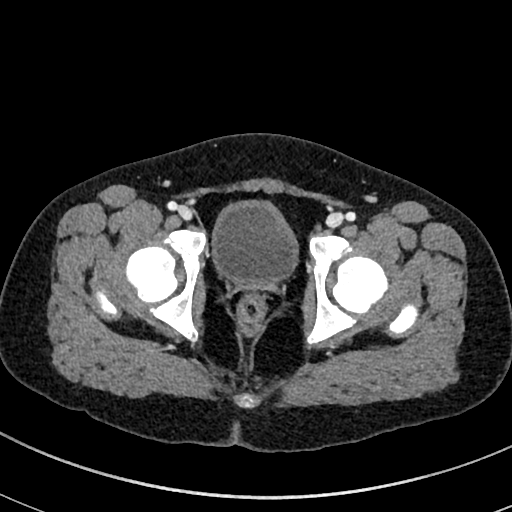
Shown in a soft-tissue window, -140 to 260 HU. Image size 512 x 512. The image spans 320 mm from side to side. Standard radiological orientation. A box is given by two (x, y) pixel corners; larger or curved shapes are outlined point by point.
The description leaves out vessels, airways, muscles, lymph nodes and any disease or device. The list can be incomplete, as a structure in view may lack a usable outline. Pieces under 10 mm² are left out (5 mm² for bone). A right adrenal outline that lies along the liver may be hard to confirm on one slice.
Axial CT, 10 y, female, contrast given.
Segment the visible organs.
| Label | Position |
|---|---|
| Right proximal femur | outline (98, 290) (101, 291) (116, 308) (116, 313) (107, 313) (102, 309) (95, 296) (95, 293); (125, 247)-(177, 302) |
| Urinary bladder | outline (252, 199) (272, 202) (295, 236) (298, 262) (293, 272) (283, 280) (269, 283) (235, 282) (220, 275) (212, 261) (211, 234) (221, 210) (233, 202) |
| Rectum | (235, 292)-(267, 338) |
| Left proximal femur | (333, 256)-(387, 313); (389, 303)-(418, 334) |
| Other bones | outline (177, 230) (201, 232) (205, 236) (203, 249) (197, 257) (199, 269) (192, 292) (191, 319) (197, 332) (197, 337) (194, 341) (191, 341) (169, 324) (157, 318) (150, 310) (179, 295) (185, 287) (187, 276) (184, 260) (181, 254) (169, 243) (164, 242) (172, 232); outline (328, 235) (343, 238) (348, 243) (351, 251) (344, 252) (343, 250) (339, 258) (331, 261) (324, 283) (325, 294) (333, 305) (354, 319) (355, 322) (351, 326) (325, 339) (310, 343) (308, 337) (314, 327) (317, 311) (317, 293) (314, 276) (316, 260) (310, 251) (310, 240) (313, 237) |
| Skin surface | outline (252, 132) (282, 134) (315, 142) (403, 178) (454, 206) (479, 229) (497, 259) (510, 289) (511, 300) (510, 372) (486, 399) (459, 415) (365, 441) (307, 453) (261, 454) (235, 447) (168, 445) (134, 437) (54, 403) (24, 386) (1, 365) (1, 281) (28, 228) (52, 200) (72, 186) (117, 166) (212, 138) |